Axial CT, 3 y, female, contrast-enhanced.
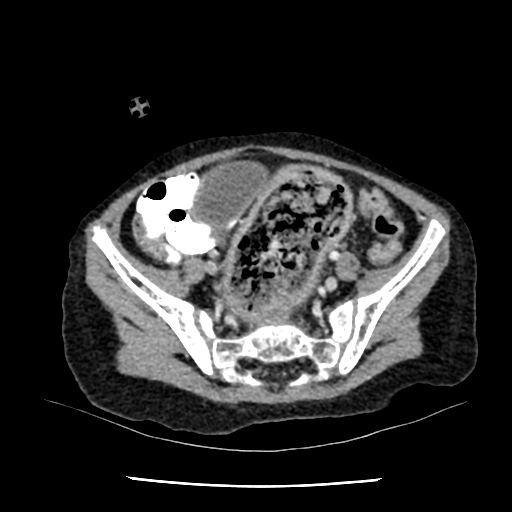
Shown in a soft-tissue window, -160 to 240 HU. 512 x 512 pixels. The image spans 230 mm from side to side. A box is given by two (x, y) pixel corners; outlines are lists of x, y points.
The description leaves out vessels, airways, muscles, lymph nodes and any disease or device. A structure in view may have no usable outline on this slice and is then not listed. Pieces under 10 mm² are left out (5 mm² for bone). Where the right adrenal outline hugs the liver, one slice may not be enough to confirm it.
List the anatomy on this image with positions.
Large intestine: outline (137, 213) (141, 214) (143, 218) (145, 231) (147, 235) (149, 237) (159, 238) (163, 243) (166, 251) (166, 257) (162, 261) (154, 260) (147, 257) (138, 247) (132, 232) (132, 219) (134, 215); outline (294, 162) (312, 163) (325, 167) (339, 174) (341, 178) (326, 172) (292, 172) (277, 177) (264, 190) (274, 171) (284, 164); outline (367, 185) (375, 185) (386, 194) (405, 226) (402, 238) (403, 250) (393, 263) (385, 267) (372, 265) (365, 253) (366, 249) (374, 243) (377, 237) (372, 229) (371, 220) (366, 220) (358, 210) (357, 193) (362, 187). Small intestine: outline (193, 171) (199, 174) (199, 180) (188, 213) (195, 223) (210, 228) (215, 246) (206, 253) (188, 255) (180, 267) (171, 269) (164, 263) (168, 254) (163, 240) (148, 234) (145, 218) (136, 209) (136, 201) (141, 192) (153, 181); (228, 218)-(238, 229). Urinary bladder: outline (239, 160) (255, 161) (269, 170) (269, 177) (253, 201) (240, 216) (234, 216) (220, 227) (212, 227) (207, 223) (195, 221) (190, 212) (194, 206) (195, 195) (203, 174) (221, 164). The rectum is at outline (297, 173) (325, 174) (345, 183) (354, 199) (351, 217) (325, 256) (311, 291) (293, 310) (269, 322) (242, 321) (229, 312) (223, 299) (226, 251) (265, 191) (276, 180). The bones are at outline (95, 226) (106, 231) (115, 248) (144, 277) (166, 293) (193, 307) (194, 325) (209, 352) (211, 374) (205, 373) (200, 368) (169, 324) (120, 277) (106, 255) (92, 239); (199, 311)-(214, 338); outline (348, 301) (353, 306) (351, 331) (345, 341) (338, 343) (339, 355) (335, 364) (323, 369) (327, 373) (326, 378) (318, 377) (318, 364) (306, 353) (276, 361) (263, 361) (249, 355) (238, 358) (232, 367) (233, 371) (241, 377) (249, 374) (259, 382) (257, 385) (237, 378) (227, 380) (222, 373) (223, 369) (214, 363) (214, 340) (239, 340) (264, 326) (288, 325) (309, 338) (318, 336) (324, 340) (330, 339) (334, 331) (329, 316); (291, 375)-(308, 385); outline (433, 219) (443, 228) (443, 235) (425, 263) (385, 307) (356, 363) (349, 371) (341, 373) (339, 362) (353, 337) (358, 298) (379, 290) (405, 266) (420, 246). Skin surface at outline (282, 131) (312, 134) (350, 148) (434, 192) (457, 211) (469, 231) (476, 260) (477, 354) (471, 370) (461, 380) (449, 385) (410, 388) (368, 413) (263, 423) (216, 436) (190, 434) (131, 421) (94, 406) (73, 377) (62, 339) (62, 298) (69, 249) (79, 224) (128, 178) (173, 148) (210, 137).